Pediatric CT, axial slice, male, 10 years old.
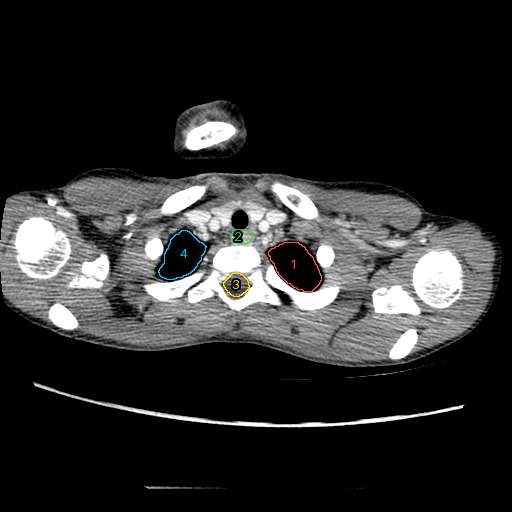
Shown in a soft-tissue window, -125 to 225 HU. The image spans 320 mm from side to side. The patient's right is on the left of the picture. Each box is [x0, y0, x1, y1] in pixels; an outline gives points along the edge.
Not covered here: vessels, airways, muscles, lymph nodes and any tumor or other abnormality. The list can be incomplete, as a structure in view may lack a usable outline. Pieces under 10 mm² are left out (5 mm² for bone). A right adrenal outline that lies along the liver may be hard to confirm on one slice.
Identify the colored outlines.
1: left lung
2: esophagus
3: spinal canal
4: right lung
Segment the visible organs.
Right lung: [158, 230, 206, 279]; 6.1 cm²
Spinal canal: [223, 272, 249, 296]
Esophagus: [231, 230, 252, 243]; 1.1 cm²
Left lung: [268, 242, 321, 291]; 7.1 cm²
Bones: outline 40,217 48,221 56,232 60,231 65,235 70,250 68,258 58,268 57,272 45,278 32,277 22,270 18,264 17,256 19,253 15,246 16,234 20,225 30,218; [49, 303, 77, 329]; outline 103,254 106,256 108,261 108,270 106,276 100,281 102,284 99,287 79,287 70,285 70,282 75,278 79,279 82,276 86,278 88,277 81,270 84,262 92,262; [145, 237, 162, 259]; outline 195,274 201,274 199,279 190,285 180,296 169,298 169,300 160,300 154,297 147,291 145,287 147,285 155,283 174,282; outline 193,186 202,186 204,188 202,195 198,199 179,211 173,213 166,213 162,211 162,207 165,201 171,195; [186, 121, 235, 149]; outline 257,270 261,272 262,279 276,295 278,303 256,301 238,310 232,308 214,289 211,291 212,295 209,297 195,302 188,300 188,293 205,281 213,271 216,271 220,278 224,276 224,278 220,279 218,282 224,293 231,300 240,299 252,286 253,282 249,277; [213, 245, 260, 272]; outline 270,266 272,266 275,273 282,281 297,292 312,293 327,287 335,286 337,287 338,291 335,297 323,307 311,310 301,308 295,303 289,293 273,286 268,282 266,279 266,272; outline 275,184 280,184 283,186 296,189 307,196 311,200 317,211 316,216 311,218 305,218 297,214 287,206 274,191 273,186; [316, 245, 334, 267]; [372, 285, 419, 315]; outline 409,329 414,329 417,334 417,339 413,347 402,357 390,357 389,353 394,344 401,335; [412, 251, 461, 307]
Skin surface: outline 102,167 126,168 166,177 184,176 215,167 312,180 359,180 386,184 410,195 431,212 468,220 491,232 501,249 497,288 483,317 465,335 422,359 388,368 327,365 249,343 205,343 167,350 134,351 69,338 25,319 2,298 1,213 9,199 19,192 60,186 83,172; outline 212,101 229,102 240,111 245,122 245,140 235,154 217,163 210,164 186,159 174,147 176,123 182,113 189,108